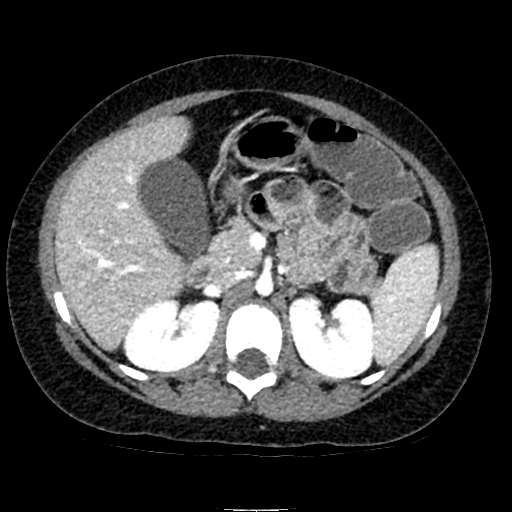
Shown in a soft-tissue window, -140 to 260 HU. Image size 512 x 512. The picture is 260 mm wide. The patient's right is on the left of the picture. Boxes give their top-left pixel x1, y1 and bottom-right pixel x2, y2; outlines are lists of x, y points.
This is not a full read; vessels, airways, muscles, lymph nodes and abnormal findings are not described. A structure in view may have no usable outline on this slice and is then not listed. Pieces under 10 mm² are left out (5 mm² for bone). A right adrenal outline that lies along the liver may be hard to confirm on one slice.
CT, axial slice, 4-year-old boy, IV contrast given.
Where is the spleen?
Outline [428, 243, 434, 244, 438, 251, 438, 274, 433, 299, 423, 322, 408, 345, 392, 361, 380, 364, 373, 354, 374, 300, 394, 261, 404, 252].
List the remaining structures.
- Vertebral canal: outline [249, 349, 259, 351, 265, 359, 265, 369, 261, 374, 256, 376, 247, 376, 242, 374, 239, 371, 236, 364, 238, 356, 243, 351]
- Liver: outline [173, 115, 189, 120, 189, 139, 179, 152, 154, 159, 141, 168, 136, 179, 136, 193, 141, 208, 166, 246, 183, 259, 183, 288, 178, 294, 154, 301, 142, 309, 127, 326, 116, 348, 105, 350, 80, 323, 59, 278, 55, 244, 60, 207, 74, 174, 95, 151, 128, 130]
- Gallbladder: outline [162, 158, 184, 161, 201, 182, 207, 207, 209, 235, 205, 249, 199, 254, 186, 253, 168, 240, 140, 202, 140, 173, 148, 164]
- Stomach: outline [234, 177, 238, 178, 243, 183, 245, 191, 239, 198, 235, 200, 228, 200, 223, 196, 221, 188, 222, 185, 228, 179]; outline [267, 117, 281, 117, 290, 120, 299, 130, 304, 147, 295, 159, 285, 165, 267, 170, 255, 169, 245, 165, 235, 156, 233, 146, 240, 133]
- Pancreas: outline [238, 219, 245, 220, 252, 227, 248, 234, 248, 239, 251, 246, 260, 252, 260, 260, 259, 263, 252, 268, 222, 271, 220, 269, 219, 261, 213, 255, 208, 253, 209, 245, 216, 235, 220, 232, 229, 230, 233, 223]; x1=352 y1=278 x2=382 y2=299
- Duodenum: outline [207, 257, 212, 257, 217, 262, 217, 269, 214, 275, 210, 280, 203, 285, 192, 286, 188, 284, 187, 273, 190, 267, 194, 263]
- Small bowel: outline [287, 175, 297, 176, 308, 183, 317, 179, 329, 180, 343, 189, 351, 204, 350, 209, 364, 218, 367, 253, 378, 264, 373, 278, 351, 287, 347, 292, 333, 291, 326, 282, 289, 281, 277, 243, 285, 232, 282, 229, 264, 229, 244, 209, 249, 194, 270, 180]
- Large bowel: outline [298, 112, 310, 117, 325, 116, 351, 126, 393, 152, 420, 184, 415, 199, 429, 215, 429, 236, 400, 251, 382, 251, 374, 247, 367, 236, 367, 221, 374, 210, 353, 202, 343, 184, 311, 160, 302, 131, 293, 120]
- Right kidney: outline [164, 300, 178, 302, 178, 313, 184, 306, 203, 300, 214, 302, 219, 309, 215, 333, 205, 352, 192, 364, 176, 371, 155, 371, 141, 367, 127, 356, 124, 348, 126, 334, 132, 322, 146, 308]
- Left kidney: outline [304, 297, 317, 302, 320, 312, 317, 326, 323, 332, 328, 327, 334, 328, 339, 324, 331, 313, 340, 302, 356, 300, 368, 309, 371, 317, 371, 359, 364, 370, 348, 377, 331, 377, 317, 371, 303, 360, 292, 333, 290, 307, 296, 299]
- Bone: x1=54 y1=292 x2=70 y2=322; x1=120 y1=365 x2=147 y2=379; outline [251, 304, 269, 310, 278, 319, 280, 324, 282, 331, 281, 345, 274, 364, 269, 363, 266, 354, 256, 347, 243, 349, 236, 354, 233, 360, 228, 357, 226, 351, 226, 332, 229, 319, 237, 309]; outline [230, 371, 234, 371, 249, 380, 253, 380, 257, 377, 270, 372, 273, 372, 276, 378, 273, 384, 261, 388, 250, 398, 248, 398, 246, 394, 236, 385, 230, 383, 227, 380, 226, 377]; x1=361 y1=371 x2=383 y2=384; x1=425 y1=305 x2=440 y2=336
- Body surface (skin): outline [223, 54, 302, 60, 381, 90, 406, 106, 430, 128, 467, 181, 479, 207, 489, 244, 489, 311, 477, 357, 463, 386, 448, 407, 420, 431, 379, 446, 312, 445, 295, 448, 189, 443, 115, 434, 86, 425, 64, 412, 43, 392, 28, 369, 12, 327, 4, 264, 14, 214, 36, 170, 64, 134, 117, 89, 174, 64]